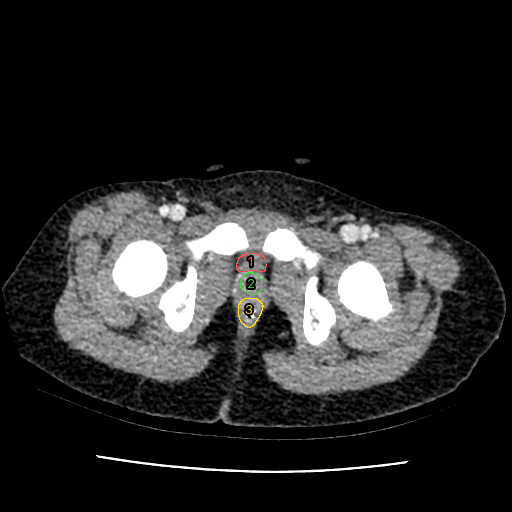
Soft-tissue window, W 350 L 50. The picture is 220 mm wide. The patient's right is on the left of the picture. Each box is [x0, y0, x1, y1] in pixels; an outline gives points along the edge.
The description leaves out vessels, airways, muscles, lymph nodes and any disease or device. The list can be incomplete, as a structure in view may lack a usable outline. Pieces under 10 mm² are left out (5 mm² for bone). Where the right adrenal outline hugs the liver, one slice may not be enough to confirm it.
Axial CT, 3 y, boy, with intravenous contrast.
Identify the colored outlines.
1: small intestine
2: prostate
3: rectum
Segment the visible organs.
| Label | Position |
|---|---|
| Small intestine | [236, 253, 266, 271] |
| Rectum | [238, 298, 263, 327] |
| Prostate | [240, 272, 261, 294] |
| Bones | [112, 240, 167, 297]; outline 190,266 194,268 197,279 194,312 192,320 188,326 185,329 177,332 166,322 165,314 159,307 159,302 162,295 176,282 181,282 186,278 188,268; outline 225,223 235,223 240,227 245,233 248,241 248,246 228,255 220,254 209,249 204,251 199,258 195,258 187,243 203,238 217,226; outline 278,228 287,229 291,231 307,250 318,256 317,261 312,267 309,268 302,257 295,257 291,260 280,260 273,254 264,251 263,246 268,234; [303, 276, 336, 345]; [338, 261, 392, 320] |
| Skin surface | outline 248,170 300,174 376,206 428,218 462,236 485,255 505,292 506,308 492,344 458,387 421,407 364,423 315,429 239,428 151,417 92,399 60,383 23,355 1,302 1,287 37,233 60,206 86,190 105,184 |